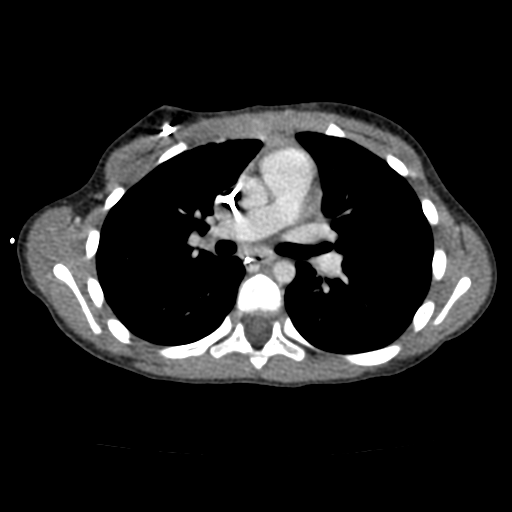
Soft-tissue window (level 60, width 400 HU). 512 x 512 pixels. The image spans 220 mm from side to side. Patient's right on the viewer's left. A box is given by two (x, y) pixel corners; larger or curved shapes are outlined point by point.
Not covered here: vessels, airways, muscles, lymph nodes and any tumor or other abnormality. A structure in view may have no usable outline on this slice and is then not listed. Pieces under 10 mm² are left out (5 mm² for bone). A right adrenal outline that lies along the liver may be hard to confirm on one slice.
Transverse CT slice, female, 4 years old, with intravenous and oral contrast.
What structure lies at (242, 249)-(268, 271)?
Esophagus.
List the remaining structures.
Right lung: outline (236, 140) (256, 140) (259, 148) (235, 180) (213, 197) (210, 212) (204, 214) (199, 207) (194, 208) (191, 217) (196, 224) (184, 243) (192, 260) (202, 251) (218, 256) (216, 245) (223, 240) (234, 245) (234, 251) (227, 257) (239, 260) (243, 274) (237, 284) (233, 304) (212, 331) (193, 341) (157, 343) (141, 337) (117, 315) (100, 282) (97, 255) (104, 223) (126, 193) (161, 164) (201, 146)
Spinal canal: (244, 315)-(271, 345)
Left lung: outline (302, 131) (347, 138) (381, 157) (413, 187) (432, 229) (434, 248) (429, 291) (407, 329) (395, 341) (379, 349) (353, 354) (321, 350) (298, 332) (285, 312) (284, 289) (295, 273) (289, 257) (296, 245) (316, 244) (329, 231) (320, 212) (321, 192) (314, 163) (296, 141) (296, 135) with a hole (324, 253) (333, 253) (339, 258) (340, 270) (336, 274) (325, 274) (315, 263) (315, 258)
Bones: outline (56, 264) (62, 264) (70, 272) (94, 321) (100, 329) (98, 333) (94, 332) (91, 328) (86, 315) (72, 289) (64, 281) (59, 279) (54, 274) (53, 268); (86, 230)-(99, 257); (87, 278)-(103, 307); (104, 188)-(123, 209); (108, 319)-(129, 343); (159, 143)-(185, 161); outline (227, 317) (229, 317) (231, 324) (229, 331) (209, 345) (202, 353) (198, 355) (190, 355) (183, 358) (166, 357) (161, 353) (163, 350) (167, 348) (182, 346) (201, 340) (219, 328); outline (276, 322) (279, 324) (283, 337) (303, 351) (303, 357) (300, 360) (296, 360) (282, 353) (275, 353) (269, 355) (265, 362) (259, 368) (257, 368) (250, 360) (254, 355) (253, 353) (244, 353) (232, 350) (219, 357) (215, 357) (210, 351) (212, 347) (218, 346) (227, 340) (233, 334) (236, 326) (240, 324) (243, 328) (244, 337) (251, 349) (254, 352) (260, 352) (271, 338) (273, 327); (238, 274)-(280, 311); outline (287, 319) (289, 319) (292, 326) (308, 345) (291, 337) (284, 331) (284, 324); (326, 124)-(344, 136); outline (390, 346) (398, 346) (399, 350) (395, 355) (382, 363) (373, 365) (361, 365) (354, 363) (347, 358) (347, 356) (372, 352); (387, 155)-(408, 175); (414, 301)-(433, 330); (422, 199)-(438, 223); (432, 250)-(446, 279); outline (463, 277) (469, 278) (469, 287) (454, 301) (443, 319) (439, 323) (435, 324) (434, 321) (448, 302) (458, 282)
Skin surface: outline (302, 102) (337, 102) (372, 111) (399, 125) (422, 148) (443, 183) (477, 223) (493, 253) (496, 268) (493, 294) (485, 310) (469, 328) (402, 371) (352, 382) (295, 387) (196, 384) (155, 379) (92, 355) (60, 329) (25, 283) (19, 266) (18, 239) (33, 214) (79, 187) (107, 148) (154, 110) (178, 107) (215, 111)